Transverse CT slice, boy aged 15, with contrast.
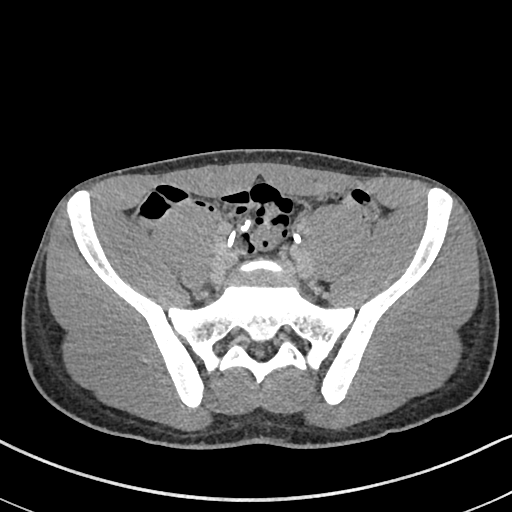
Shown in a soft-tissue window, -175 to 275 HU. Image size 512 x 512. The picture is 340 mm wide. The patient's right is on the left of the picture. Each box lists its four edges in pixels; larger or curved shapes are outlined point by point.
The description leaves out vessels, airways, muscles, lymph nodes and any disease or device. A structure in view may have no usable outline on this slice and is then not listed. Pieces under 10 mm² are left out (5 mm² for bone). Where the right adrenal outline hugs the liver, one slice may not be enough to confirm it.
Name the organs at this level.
Large bowel and small bowel.
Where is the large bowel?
Outline (159, 182) (175, 184) (186, 190) (193, 197) (211, 203) (216, 207) (217, 211) (215, 213) (209, 213) (193, 205) (183, 204) (172, 210) (155, 227) (150, 229) (143, 227) (134, 221) (134, 212) (150, 189); outline (257, 183) (272, 184) (284, 196) (292, 198) (294, 212) (290, 232) (285, 240) (269, 253) (259, 251) (245, 254) (237, 250) (237, 237) (240, 233) (247, 231) (252, 223) (257, 205) (250, 198) (250, 189); outline (355, 187) (364, 188) (371, 194) (375, 200) (380, 214) (374, 222) (365, 221) (362, 218) (360, 210) (355, 205) (350, 203) (338, 202) (333, 198) (333, 195) (336, 192) (348, 190).
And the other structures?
Small bowel: outline (239, 190) (247, 191) (249, 199) (254, 204) (254, 207) (240, 215) (235, 216) (233, 214) (235, 207) (232, 204) (220, 201) (218, 198) (222, 195)
Bone: outline (433, 188) (439, 188) (451, 197) (447, 227) (439, 251) (425, 273) (380, 316) (345, 396) (333, 404) (324, 398) (322, 385) (350, 330) (349, 325) (317, 368) (307, 364) (301, 369) (289, 364) (273, 369) (260, 381) (243, 366) (208, 370) (189, 342) (178, 334) (203, 385) (200, 402) (195, 407) (186, 405) (178, 394) (146, 319) (115, 292) (83, 256) (67, 209) (68, 201) (75, 193) (81, 190) (88, 193) (93, 227) (112, 269) (133, 290) (160, 306) (166, 315) (171, 308) (203, 308) (217, 300) (230, 286) (293, 287) (316, 306) (324, 309) (352, 308) (357, 314) (365, 303) (397, 281) (411, 263) (426, 227) (428, 193) with a hole (282, 324) (290, 325) (311, 342) (312, 347) (305, 358) (288, 342) (264, 363) (253, 360) (239, 346) (233, 346) (221, 359) (212, 351) (213, 343) (235, 326) (245, 329) (254, 339) (267, 339); left=241, top=260, right=281, bottom=271
Body surface (skin): outline (240, 148) (319, 152) (404, 170) (443, 184) (463, 201) (483, 240) (499, 306) (499, 331) (493, 364) (484, 385) (467, 404) (412, 429) (339, 447) (296, 449) (255, 443) (217, 449) (176, 449) (97, 431) (67, 416) (43, 397) (26, 367) (21, 313) (32, 262) (60, 200) (81, 182) (100, 174) (169, 158)